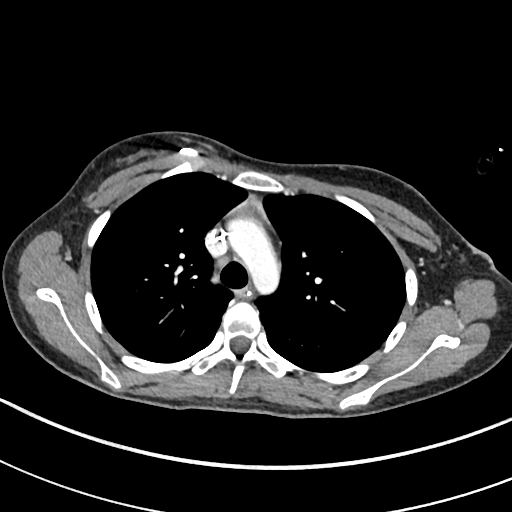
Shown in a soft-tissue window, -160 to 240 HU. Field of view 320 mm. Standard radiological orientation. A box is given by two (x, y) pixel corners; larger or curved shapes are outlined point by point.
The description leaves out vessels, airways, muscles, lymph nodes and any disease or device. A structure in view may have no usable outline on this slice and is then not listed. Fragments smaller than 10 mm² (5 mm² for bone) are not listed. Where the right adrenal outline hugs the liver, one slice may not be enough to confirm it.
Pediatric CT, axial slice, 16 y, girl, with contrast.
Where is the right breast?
Outline (154, 146) (171, 148) (173, 152) (167, 155) (140, 161) (120, 169) (117, 169) (112, 165) (117, 159) (128, 152) (139, 148).
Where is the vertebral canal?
At (230, 335)-(249, 354).
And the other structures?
Right lung: outline (193, 172) (209, 174) (243, 190) (243, 198) (203, 236) (203, 245) (211, 259) (208, 281) (213, 286) (223, 286) (232, 297) (221, 314) (213, 338) (204, 347) (177, 361) (152, 361) (127, 349) (102, 320) (92, 289) (92, 253) (104, 227) (125, 202) (159, 180) with a hole (179, 263) (184, 270) (175, 286) (173, 271)
Thymus: outline (251, 193) (260, 199) (261, 206) (267, 220) (266, 221) (255, 208) (248, 205) (242, 206) (229, 215) (227, 215) (229, 211) (246, 200)
Esophagus: (235, 286)-(255, 300)
Left lung: outline (272, 194) (320, 196) (350, 208) (382, 234) (399, 259) (405, 284) (405, 299) (399, 316) (379, 346) (348, 367) (336, 371) (306, 369) (282, 356) (268, 342) (258, 300) (273, 294) (282, 278) (282, 240) (264, 207) (265, 198) with a hole (317, 275) (323, 278) (320, 284) (313, 282)
Bone: outline (40, 288) (52, 289) (57, 294) (62, 305) (63, 312) (73, 330) (91, 350) (98, 353) (101, 361) (117, 378) (120, 385) (119, 387) (115, 387) (102, 379) (102, 370) (98, 361) (78, 341) (72, 333) (60, 309) (53, 302) (46, 301) (38, 297) (36, 292); outline (87, 293) (89, 293) (92, 296) (95, 302) (100, 319) (100, 332) (94, 327) (86, 308) (85, 296); outline (105, 212) (109, 212) (109, 216) (93, 244) (89, 245) (88, 234) (90, 229) (95, 221); outline (241, 302) (251, 306) (257, 313) (260, 327) (257, 334) (252, 338) (239, 334) (229, 339) (229, 349) (235, 356) (234, 360) (229, 358) (220, 359) (201, 374) (195, 374) (192, 371) (194, 366) (191, 363) (187, 368) (180, 370) (173, 369) (144, 373) (129, 367) (122, 360) (124, 356) (160, 364) (173, 364) (185, 360) (207, 347) (218, 332) (224, 332) (223, 320) (225, 314) (232, 306); (162, 162)-(192, 177); (229, 365)-(243, 393); (233, 172)-(282, 191); outline (262, 332) (265, 335) (268, 345) (277, 354) (296, 366) (298, 369) (293, 368) (287, 370) (282, 376) (276, 377) (256, 359) (249, 359) (243, 361) (244, 355) (250, 348) (252, 342) (256, 342) (258, 340) (258, 336); outline (362, 364) (368, 367) (366, 371) (357, 379) (345, 383) (332, 383) (322, 379) (319, 376) (319, 374) (339, 372); outline (337, 196) (343, 196) (360, 204) (370, 213) (373, 217) (373, 220) (340, 201) (337, 198); outline (440, 334) (457, 337) (460, 342) (455, 348) (440, 346) (432, 350) (425, 355) (417, 365) (383, 383) (374, 391) (366, 403) (353, 404) (343, 408) (340, 406) (340, 402) (343, 399) (363, 391) (386, 378) (403, 372) (428, 350) (433, 341); outline (400, 322) (405, 323) (404, 332) (397, 343) (389, 351) (384, 351) (386, 341) (389, 335); (406, 269)-(417, 304)
Body surface (skin): outline (148, 132) (191, 132) (262, 160) (295, 165) (354, 164) (374, 168) (402, 180) (510, 278) (510, 353) (462, 387) (362, 417) (289, 419) (259, 412) (164, 409) (119, 399) (67, 377) (48, 363) (18, 330) (1, 294) (1, 259) (16, 238) (69, 190) (101, 152) (121, 140)